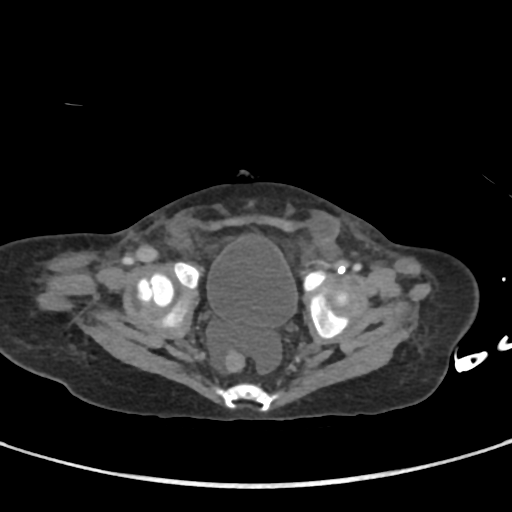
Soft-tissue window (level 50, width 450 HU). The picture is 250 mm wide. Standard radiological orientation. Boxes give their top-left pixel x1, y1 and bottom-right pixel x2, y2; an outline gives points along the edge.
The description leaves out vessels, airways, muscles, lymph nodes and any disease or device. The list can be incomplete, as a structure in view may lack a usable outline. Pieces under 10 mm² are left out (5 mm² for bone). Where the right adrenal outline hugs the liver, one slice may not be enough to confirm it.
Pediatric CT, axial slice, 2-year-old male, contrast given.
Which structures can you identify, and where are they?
[{"structure": "right femoral head", "location": ["x1=137 y1=274 x2=173 y2=307"]},
{"structure": "urinary bladder", "location": ["outline [249, 235, 270, 241, 283, 257, 293, 278, 297, 294, 295, 310, 285, 322, 276, 326, 260, 327, 226, 319, 213, 309, 208, 298, 207, 281, 213, 262, 229, 244]"]},
{"structure": "rectum", "location": ["x1=226 y1=349 x2=244 y2=372"]},
{"structure": "left femoral head", "location": ["x1=333 y1=291 x2=350 y2=307"]},
{"structure": "other bones", "location": ["x1=165 y1=313 x2=174 y2=325", "x1=174 y1=263 x2=198 y2=287", "outline [241, 385, 254, 386, 269, 397, 274, 397, 270, 401, 266, 409, 262, 409, 263, 404, 261, 402, 255, 399, 249, 399, 240, 396, 231, 400, 231, 403, 233, 405, 232, 407, 227, 405, 224, 397, 218, 391, 220, 390, 223, 392, 227, 392, 230, 389]", "x1=305 y1=272 x2=324 y2=290", "outline [320, 295, 323, 298, 323, 304, 326, 309, 329, 310, 336, 317, 344, 318, 347, 321, 344, 327, 338, 333, 331, 337, 322, 336, 318, 332, 312, 318, 310, 308, 312, 299]"]},
{"structure": "skin surface", "location": ["outline [263, 180, 288, 184, 320, 196, 392, 240, 442, 251, 462, 262, 470, 271, 479, 294, 474, 320, 468, 332, 452, 348, 445, 378, 422, 401, 374, 415, 322, 416, 296, 421, 149, 417, 97, 409, 54, 381, 1, 358, 1, 242, 44, 234, 108, 233, 125, 228, 198, 190, 227, 182, 256, 184]"]}]